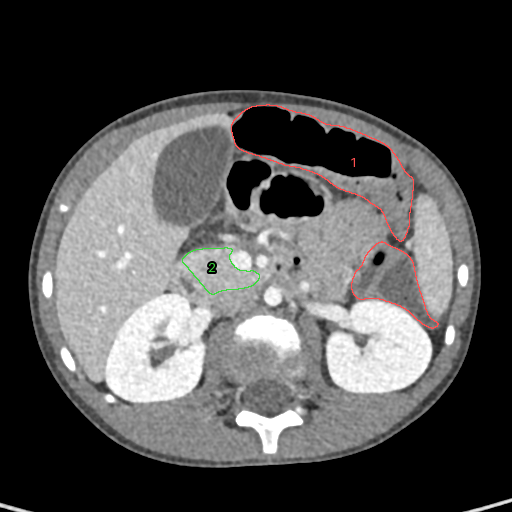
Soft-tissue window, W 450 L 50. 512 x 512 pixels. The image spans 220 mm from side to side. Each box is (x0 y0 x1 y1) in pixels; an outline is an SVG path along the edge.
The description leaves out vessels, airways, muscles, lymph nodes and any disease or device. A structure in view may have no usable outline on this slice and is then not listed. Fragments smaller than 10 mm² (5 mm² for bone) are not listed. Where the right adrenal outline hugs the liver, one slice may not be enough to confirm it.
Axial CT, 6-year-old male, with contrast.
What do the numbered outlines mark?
1: large intestine
2: pancreas
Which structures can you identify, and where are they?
Spinal canal: (242 377 289 412)
Liver: outline M205 115H224L230 121L205 122L183 129L164 141L155 154L149 181L151 211L164 226L187 233L177 249L166 286L121 322L109 345L102 378L94 381L71 351L58 316L56 265L68 222L95 180L132 143L155 130Z
Gallbladder: outline M207 124L226 126L233 143V154L219 194L200 222L190 227H170L159 221L152 209L151 182L156 157L163 145L176 134Z
Spleen: outline M420 193L431 197L437 204L451 249V294L447 308L437 319L430 313L424 299L413 249L415 207Z
Pancreas: (182 247 259 294)
Duodenum: outline M176 263L181 264L202 288L207 296L205 300L198 303H194L182 293L175 291L170 287V273L172 267Z
Small intestine: outline M246 156L266 160L279 170L307 174L324 185L332 193L334 201L356 198L371 205L382 216L387 234L375 241L363 255L351 275L343 303L316 299L305 280L297 285L308 296L294 297L265 277L262 271L272 256L270 243L273 240L294 242L281 229L268 227L254 232L237 225L222 226L224 183L230 165L235 159Z
Large intestine: outline M266 104L309 114L326 124L350 128L387 145L413 179L409 226L403 240L396 239L381 210L363 197L340 189L311 171L239 149L231 132L233 120L251 106Z; outline M381 241L403 251L412 260L425 308L429 316L438 323L437 326L431 328L422 324L407 310L394 303L378 298L359 299L353 294L351 282L355 271L362 264L367 252Z
Right kidney: outline M163 294L182 296L189 303L191 312L177 337L157 335L151 340L149 364L157 366L190 344L200 342L204 345L201 373L189 391L176 397L151 402L130 401L114 393L106 383L108 355L126 319L146 302Z
Left kidney: outline M362 300L382 301L403 310L429 337V363L405 387L387 392H357L344 389L332 380L326 358L329 336L335 331L344 332L360 348L369 339L366 333L357 331L350 324L351 307Z
Bones: (42 272 52 297); (60 204 67 211); (61 347 75 370); (105 394 114 402); outline M257 315H271L275 318L286 320L290 323L299 339V348L285 351L282 357L268 342L255 339L242 340L240 336L236 334V328L247 319Z; outline M297 408L301 410L298 415L301 418L302 422L299 425L287 426L281 430L277 437V447L274 453L264 452L262 439L259 433L253 427L241 426L236 422L237 415L243 410L250 411L267 418H273L288 410L295 411Z; (445 326 454 344); (458 265 467 285)
Skin surface: outline M216 90L314 97L366 112L408 134L430 150L451 173L464 194L475 225L481 268L477 311L465 357L446 390L423 414L375 446L345 457L309 463L221 469L169 465L123 447L98 429L68 398L43 357L30 312L28 272L38 220L58 175L92 136L114 120L167 98Z